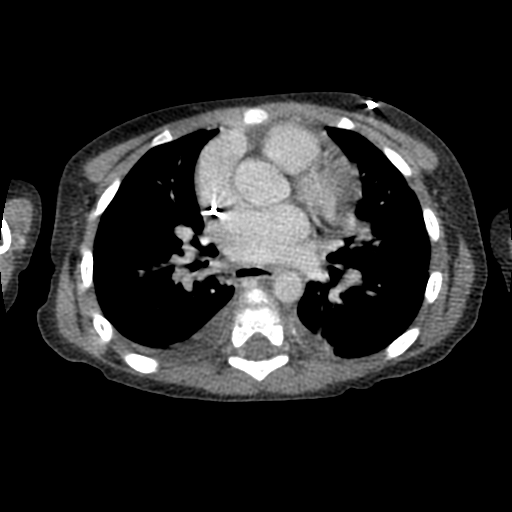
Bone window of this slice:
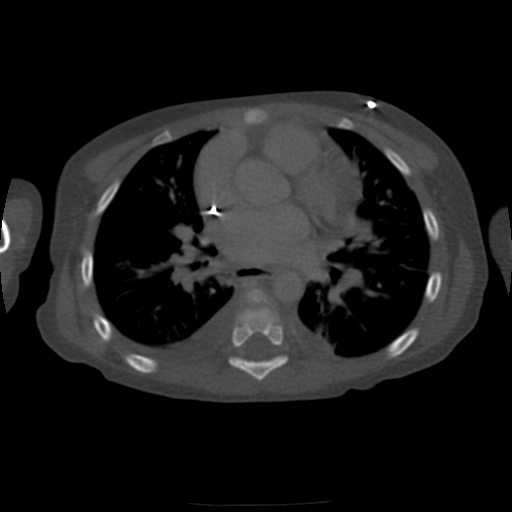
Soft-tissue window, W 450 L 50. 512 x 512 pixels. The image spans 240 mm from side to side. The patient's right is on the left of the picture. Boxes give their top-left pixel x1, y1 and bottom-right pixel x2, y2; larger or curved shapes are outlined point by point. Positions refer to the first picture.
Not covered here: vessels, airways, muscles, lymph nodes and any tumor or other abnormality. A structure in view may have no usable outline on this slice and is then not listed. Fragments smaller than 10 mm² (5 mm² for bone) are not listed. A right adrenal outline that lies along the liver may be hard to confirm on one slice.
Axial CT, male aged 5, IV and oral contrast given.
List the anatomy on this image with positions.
- Right lung: outline [202, 130, 212, 132, 212, 135, 199, 150, 192, 173, 201, 227, 196, 230, 190, 224, 176, 224, 170, 231, 181, 243, 179, 252, 148, 269, 138, 269, 137, 275, 142, 278, 170, 268, 171, 281, 188, 294, 193, 295, 198, 284, 214, 280, 220, 286, 230, 288, 231, 295, 187, 337, 162, 345, 141, 343, 114, 325, 98, 299, 94, 281, 98, 228, 122, 182, 144, 155, 157, 146]
- Heart: outline [283, 121, 320, 128, 350, 161, 358, 184, 353, 217, 336, 242, 312, 259, 288, 263, 234, 261, 217, 248, 202, 220, 194, 183, 198, 159, 207, 143, 221, 132]
- Esophagus: outline [248, 264, 263, 266, 271, 270, 273, 272, 273, 276, 267, 281, 247, 283, 238, 282, 234, 278, 234, 270, 240, 266]
- Spinal canal: outline [256, 333, 262, 334, 269, 341, 272, 347, 271, 352, 261, 359, 250, 358, 244, 350, 246, 342, 250, 337]
- Left lung: outline [330, 128, 350, 130, 363, 136, 398, 170, 419, 202, 430, 246, 427, 282, 414, 319, 385, 347, 360, 357, 337, 355, 322, 336, 303, 324, 297, 312, 298, 302, 310, 282, 326, 286, 328, 298, 333, 303, 340, 300, 344, 290, 358, 285, 362, 275, 357, 269, 332, 263, 328, 257, 343, 248, 361, 246, 374, 239, 370, 225, 355, 212, 362, 196, 360, 173, 330, 137]
- Bones: x1=1 y1=220 x2=11 y2=253; x1=80 y1=250 x2=92 y2=287; x1=93 y1=180 x2=119 y2=215; x1=93 y1=313 x2=112 y2=341; x1=125 y1=354 x2=156 y2=373; x1=153 y1=130 x2=171 y2=144; outline [281, 355, 286, 356, 287, 361, 269, 372, 260, 380, 256, 379, 245, 371, 237, 367, 234, 367, 228, 361, 231, 357, 238, 357, 244, 360, 257, 362, 262, 360, 270, 360, 276, 356]; outline [258, 307, 267, 307, 275, 313, 279, 320, 277, 323, 282, 327, 282, 342, 279, 345, 275, 345, 261, 332, 255, 331, 241, 345, 236, 347, 232, 341, 232, 332, 238, 315, 247, 308, 257, 309]; x1=246 y1=109 x2=265 y2=123; x1=246 y1=288 x2=267 y2=303; x1=338 y1=118 x2=353 y2=128; x1=384 y1=148 x2=411 y2=175; outline [414, 328, 418, 330, 418, 334, 415, 339, 400, 354, 390, 357, 388, 355, 387, 350, 389, 346, 401, 335]; x1=424 y1=208 x2=439 y2=240; x1=425 y1=272 x2=442 y2=302
- Skin surface: outline [312, 91, 356, 94, 384, 102, 410, 115, 432, 131, 454, 155, 479, 213, 488, 220, 510, 219, 510, 277, 496, 273, 489, 279, 474, 323, 438, 361, 405, 375, 323, 398, 243, 402, 178, 398, 119, 383, 92, 367, 60, 355, 47, 343, 38, 321, 50, 282, 50, 262, 43, 250, 31, 259, 14, 289, 1, 293, 1, 207, 15, 186, 26, 184, 44, 197, 50, 197, 67, 163, 81, 148, 108, 130, 149, 112, 209, 100]